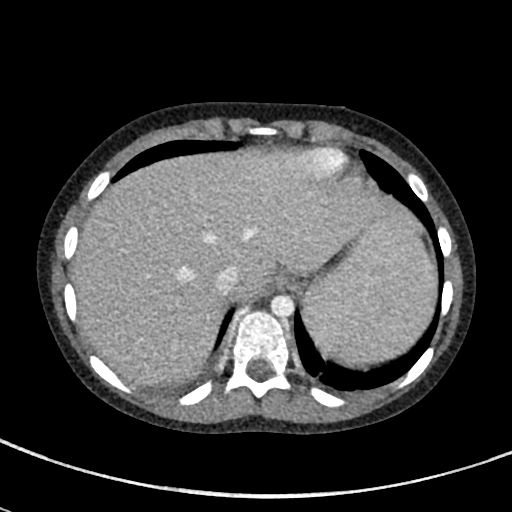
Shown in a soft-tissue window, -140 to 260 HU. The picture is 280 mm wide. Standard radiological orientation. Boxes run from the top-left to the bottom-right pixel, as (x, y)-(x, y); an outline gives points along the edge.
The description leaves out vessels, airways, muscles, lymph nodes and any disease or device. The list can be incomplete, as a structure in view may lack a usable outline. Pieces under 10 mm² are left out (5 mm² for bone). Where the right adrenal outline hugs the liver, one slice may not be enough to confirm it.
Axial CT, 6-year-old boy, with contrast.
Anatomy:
The liver is at outline (254, 147) (272, 147) (284, 152) (274, 164) (274, 170) (281, 175) (325, 182) (370, 175) (382, 192) (416, 218) (423, 233) (398, 217) (379, 215) (308, 276) (300, 276) (277, 261) (271, 292) (264, 297) (235, 303) (225, 311) (209, 352) (190, 381) (171, 386) (138, 386) (127, 382) (97, 353) (78, 318) (74, 265) (88, 214) (108, 188) (137, 170) (175, 157). The right lung is at outline (182, 140) (230, 143) (233, 146) (223, 149) (206, 149) (203, 151) (195, 151) (193, 153) (181, 153) (179, 155) (163, 157) (142, 165) (132, 171) (129, 171) (120, 177) (117, 176) (118, 173) (139, 154) (162, 144) (166, 144) (168, 142) (177, 142). Vertebral canal: outline (256, 356) (266, 358) (271, 366) (272, 371) (270, 376) (263, 381) (258, 381) (252, 378) (246, 372) (246, 368) (249, 361). The esophagus is at (275, 271)-(294, 289). The heart is at outline (320, 146) (336, 148) (345, 153) (350, 159) (346, 170) (336, 179) (325, 180) (303, 174) (280, 173) (276, 170) (276, 163) (280, 159) (302, 150). Left lung at outline (297, 313) (324, 355) (342, 364) (361, 368) (385, 362) (405, 352) (420, 337) (434, 317) (436, 326) (427, 348) (402, 376) (375, 389) (340, 392) (319, 384) (303, 368) (293, 335) (293, 322); outline (361, 150) (370, 151) (393, 166) (428, 209) (434, 223) (440, 253) (440, 275) (436, 253) (426, 230) (409, 210) (379, 188) (366, 171) (359, 157). Spleen: outline (381, 217) (403, 222) (422, 240) (435, 277) (435, 305) (426, 327) (407, 350) (368, 367) (354, 368) (333, 361) (318, 347) (303, 322) (302, 300) (308, 287) (327, 275) (368, 225). The bone is at (64, 227)-(77, 258); (64, 284)-(76, 319); (88, 172)-(108, 198); outline (92, 356) (99, 359) (129, 391) (120, 389) (104, 379) (93, 368) (90, 362) (90, 358); outline (208, 382) (210, 384) (210, 390) (205, 397) (193, 404) (183, 404) (180, 402) (180, 400) (184, 396); outline (257, 312) (275, 320) (281, 328) (281, 335) (287, 350) (287, 358) (282, 373) (289, 385) (286, 388) (271, 387) (259, 397) (246, 385) (226, 390) (226, 386) (234, 374) (234, 347) (237, 342) (240, 323) (247, 315) with a hole (255, 355) (265, 355) (272, 362) (278, 374) (261, 383) (248, 377) (245, 373) (245, 367) (248, 360); (250, 128)-(275, 134); outline (313, 388) (321, 390) (340, 399) (343, 402) (337, 406) (324, 405) (320, 403) (312, 395) (311, 392); outline (430, 348) (432, 350) (432, 356) (422, 372) (410, 382) (402, 386) (399, 386) (407, 377) (412, 367); (409, 174)-(427, 200); (438, 228)-(451, 255); (442, 281)-(452, 313). Body surface (skin): outline (196, 102) (279, 102) (349, 108) (400, 132) (441, 175) (461, 210) (471, 238) (475, 259) (475, 299) (467, 332) (453, 361) (433, 388) (416, 403) (387, 419) (327, 433) (183, 433) (141, 421) (110, 406) (89, 390) (71, 369) (50, 330) (38, 290) (37, 249) (48, 210) (75, 169) (113, 132) (150, 112).